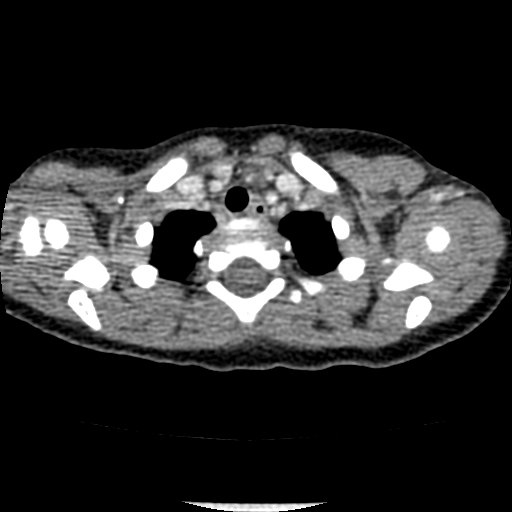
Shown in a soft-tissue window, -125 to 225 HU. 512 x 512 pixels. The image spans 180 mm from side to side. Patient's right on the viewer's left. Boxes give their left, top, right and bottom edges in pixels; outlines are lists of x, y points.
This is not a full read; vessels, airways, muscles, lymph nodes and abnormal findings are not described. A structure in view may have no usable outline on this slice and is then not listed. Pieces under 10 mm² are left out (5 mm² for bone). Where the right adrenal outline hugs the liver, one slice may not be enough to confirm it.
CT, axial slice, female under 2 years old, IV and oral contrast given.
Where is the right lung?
Outline (180, 211) (207, 214) (212, 218) (213, 225) (193, 242) (191, 252) (194, 259) (191, 268) (178, 277) (167, 277) (153, 263) (154, 234) (163, 225) (168, 216); 3.3 cm².
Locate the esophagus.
At left=253, top=203, right=265, bottom=215.
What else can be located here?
- Spinal canal: left=225, top=261, right=266, bottom=295
- Left lung: left=281, top=212, right=338, bottom=272; 2.9 cm²
- Bones: left=20, top=217, right=42, bottom=255; left=44, top=219, right=68, bottom=249; left=64, top=256, right=109, bottom=289; left=68, top=290, right=99, bottom=329; left=132, top=264, right=156, bottom=288; left=135, top=222, right=153, bottom=246; left=148, top=159, right=186, bottom=189; left=196, top=243, right=201, bottom=253; outline (277, 278) (281, 278) (284, 281) (281, 290) (275, 296) (268, 299) (255, 314) (253, 320) (249, 322) (242, 321) (223, 300) (210, 292) (206, 287) (209, 282) (216, 281) (228, 292) (240, 298) (246, 299) (263, 292) (268, 285); outline (254, 242) (260, 243) (263, 246) (264, 250) (277, 251) (279, 254) (279, 261) (274, 268) (268, 269) (253, 257) (246, 255) (235, 257) (223, 269) (220, 270) (214, 270) (208, 265) (210, 255) (214, 251) (222, 251) (228, 253) (229, 250) (227, 248) (230, 245) (252, 244); outline (296, 154) (301, 154) (305, 156) (326, 171) (332, 179) (334, 187) (330, 190) (320, 189) (302, 176) (295, 169) (292, 163) (292, 159); left=292, top=292, right=299, bottom=301; left=304, top=283, right=317, bottom=294; left=332, top=216, right=349, bottom=238; left=339, top=257, right=364, bottom=280; left=384, top=262, right=432, bottom=290; left=405, top=296, right=431, bottom=327; left=427, top=227, right=449, bottom=251
- Skin surface: outline (261, 123) (343, 127) (384, 134) (407, 144) (472, 184) (510, 218) (510, 296) (467, 334) (413, 359) (382, 367) (344, 366) (309, 370) (211, 370) (101, 352) (54, 337) (1, 306) (1, 300) (4, 300) (0, 274) (0, 229) (4, 211) (1, 200) (20, 174) (37, 159) (71, 147) (141, 146) (195, 128)